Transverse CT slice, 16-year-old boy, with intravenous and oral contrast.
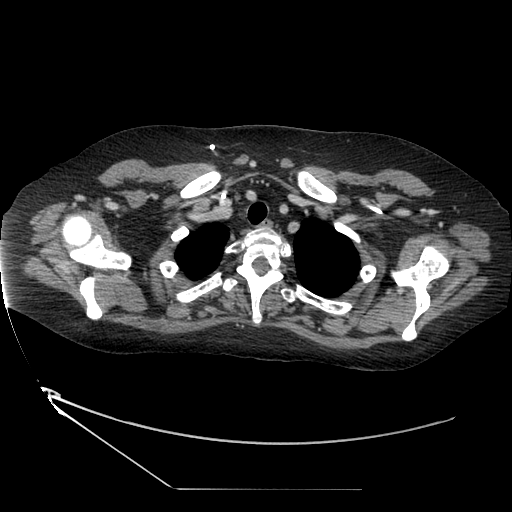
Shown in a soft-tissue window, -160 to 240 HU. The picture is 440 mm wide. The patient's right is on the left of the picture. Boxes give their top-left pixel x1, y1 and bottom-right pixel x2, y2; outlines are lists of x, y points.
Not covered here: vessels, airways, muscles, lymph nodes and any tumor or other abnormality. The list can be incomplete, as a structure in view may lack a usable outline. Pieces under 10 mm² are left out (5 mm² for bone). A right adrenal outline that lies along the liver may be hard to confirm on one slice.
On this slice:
| Label | Position |
|---|---|
| Right lung | x1=175 y1=224 x2=228 y2=279; 14.4 cm² |
| Spinal canal | x1=253 y1=256 x2=268 y2=276 |
| Esophagus | x1=261 y1=219 x2=270 y2=226 |
| Left lung | outline [310, 218, 319, 220, 346, 236, 359, 259, 359, 266, 352, 283, 344, 291, 332, 297, 319, 295, 305, 287, 296, 269, 294, 237, 302, 223]; 28.4 cm² |
| Bones | outline [71, 216, 82, 216, 85, 218, 91, 226, 91, 236, 93, 237, 98, 234, 106, 248, 126, 254, 131, 261, 129, 266, 126, 269, 100, 268, 73, 259, 70, 256, 70, 251, 63, 234, 64, 223]; outline [89, 277, 93, 278, 94, 280, 94, 296, 102, 312, 101, 315, 96, 319, 88, 316, 86, 312, 86, 302, 79, 290, 80, 283, 85, 278]; x1=160 y1=260 x2=177 y2=277; x1=171 y1=226 x2=188 y2=241; outline [216, 273, 219, 273, 220, 278, 223, 282, 227, 279, 232, 279, 236, 283, 228, 291, 225, 290, 221, 285, 218, 285, 191, 301, 184, 302, 178, 299, 178, 294, 180, 292, 204, 282]; outline [209, 170, 213, 170, 219, 174, 219, 180, 212, 188, 193, 197, 183, 197, 180, 194, 182, 189, 188, 183]; outline [258, 226, 263, 226, 276, 233, 281, 241, 289, 246, 290, 253, 279, 257, 278, 269, 282, 277, 270, 285, 261, 295, 259, 301, 261, 318, 256, 323, 252, 317, 252, 302, 248, 282, 237, 271, 237, 268, 243, 262, 246, 250, 243, 248, 227, 252, 226, 248] with a hole [260, 255, 266, 257, 272, 267, 264, 276, 259, 275, 253, 267, 253, 262]; outline [298, 286, 301, 286, 312, 294, 327, 300, 347, 302, 350, 305, 350, 308, 345, 313, 336, 314, 325, 311, 319, 307, 303, 301, 298, 297, 292, 300, 292, 291, 294, 291]; outline [303, 171, 309, 172, 316, 179, 328, 187, 334, 193, 335, 199, 332, 201, 321, 201, 307, 194, 298, 184, 298, 175, 300, 172]; outline [337, 222, 341, 222, 355, 232, 359, 238, 359, 241, 356, 241, 337, 230, 334, 226]; x1=360 y1=265 x2=375 y2=282; outline [426, 246, 431, 246, 438, 251, 447, 260, 448, 267, 444, 274, 429, 282, 426, 288, 430, 300, 429, 306, 415, 319, 414, 326, 416, 334, 412, 339, 408, 340, 402, 337, 402, 332, 414, 315, 415, 293, 411, 286, 398, 285, 394, 279, 393, 273, 415, 265] |
| Skin surface | outline [156, 124, 196, 128, 271, 124, 329, 132, 372, 132, 401, 138, 430, 150, 480, 182, 509, 217, 511, 272, 505, 305, 432, 357, 396, 371, 364, 371, 316, 361, 270, 361, 207, 353, 107, 353, 71, 341, 8, 309, 1, 296, 0, 232, 1, 220, 17, 194, 50, 168, 95, 142, 122, 130] |